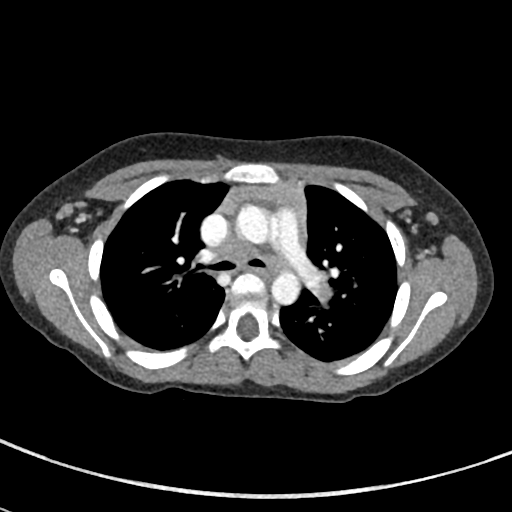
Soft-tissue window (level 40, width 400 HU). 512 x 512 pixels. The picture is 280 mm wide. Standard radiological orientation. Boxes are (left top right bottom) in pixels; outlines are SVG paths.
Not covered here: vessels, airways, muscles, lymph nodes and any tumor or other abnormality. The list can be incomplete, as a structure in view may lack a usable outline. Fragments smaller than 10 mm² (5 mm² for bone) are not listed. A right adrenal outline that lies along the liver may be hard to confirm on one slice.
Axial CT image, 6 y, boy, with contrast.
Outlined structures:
Spinal canal: (236 313 258 340)
Right lung: outline M178 180L204 185L223 184L226 191L214 209L197 224L199 247L190 257L178 255L174 262L181 270L158 284L168 286L165 292L168 294L178 290L187 278L202 275L214 282L212 290L218 286L222 289L223 300L213 322L203 334L187 343L159 349L129 335L114 318L102 289V257L106 243L122 217L153 190Z with a hole M181 210L187 213L180 230V244L175 246L169 238Z with a hole M155 263L167 265L147 274L139 272Z; 41.4 cm²
Left lung: outline M311 184L335 190L382 226L391 244L398 273L393 308L382 333L363 351L333 362L314 359L295 347L284 335L279 319L281 307L293 302L304 288L320 300H324L329 292L328 273L313 265L306 254L304 190Z; 40.8 cm²
Thymus: outline M272 184L295 186L302 190L304 194L306 216V236L304 245H301L298 238L296 210L288 203L254 197L244 199L232 214L216 211L228 192L235 186Z; 5.6 cm²
Esophagus: (242 268 269 280)
Bones: outline M53 269H60L65 274L74 303L85 321L107 347L109 354L108 355H106L103 352L101 346L81 322L74 310V307L67 293L58 285L52 283L50 280L49 274Z; (88 240 102 279); outline M93 296L98 298L105 306L111 318L113 327L117 334V338L107 334L102 329L95 318L90 303V300Z; outline M158 177H165L166 179L160 184L147 191L127 207L124 206L129 197L140 186L151 179Z; (128 349 185 368); outline M248 302L252 305L256 304L266 313L268 337L277 344V347H263L255 351L247 358H245L236 349L228 345L220 346L212 351L210 349V344L216 337L221 336L226 331L232 311Z with a hole M246 311H250L256 317L260 331L259 335L250 342L242 341L235 332L238 318Z; (213 311 224 327); (226 165 277 182); (232 274 263 293); outline M337 184L346 187L357 195L362 200L366 208L363 209L343 195L336 188Z; outline M383 339H389V345L382 356L371 366L354 374H343L338 372V370L356 360L373 345Z; outline M436 292L444 293L446 295V300L441 305L431 309L424 316L412 338L392 361L386 365V361L413 329L429 298Z; outline M388 222H390L396 228L403 241L405 257L404 262L401 265L399 264L396 258L392 243L386 229Z; outline M405 282L409 285L410 290L408 304L401 320L396 325L393 326L391 320L397 293L400 286Z
Skin surface: outline M157 132L261 140L347 135L370 139L397 150L451 192L477 226L493 273L491 299L483 317L449 354L427 370L386 392L343 402L229 397L180 390L140 393L108 383L45 338L16 311L1 289V235L28 202L74 167L121 140Z